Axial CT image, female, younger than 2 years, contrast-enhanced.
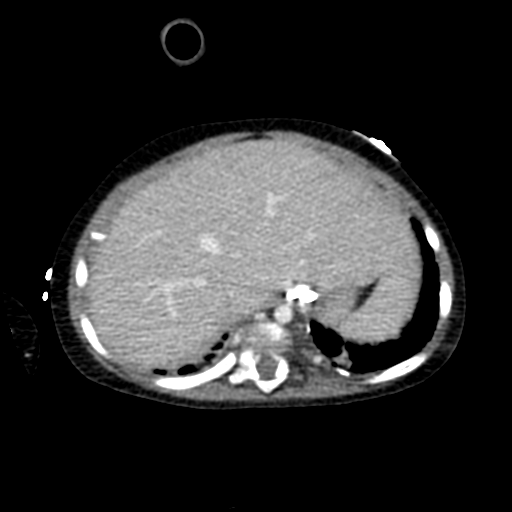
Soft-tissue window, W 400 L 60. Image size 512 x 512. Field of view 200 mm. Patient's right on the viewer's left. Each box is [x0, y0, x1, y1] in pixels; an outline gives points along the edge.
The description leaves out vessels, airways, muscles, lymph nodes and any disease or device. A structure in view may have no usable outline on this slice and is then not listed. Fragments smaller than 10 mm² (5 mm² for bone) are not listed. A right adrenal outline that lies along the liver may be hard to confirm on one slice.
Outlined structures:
- Spinal canal: [255, 353, 278, 378]
- Left lung: [314, 327, 338, 351]; outline 419,235 422,236 431,260 437,269 437,316 431,335 408,357 386,367 359,371 353,367 354,361 351,357 351,352 355,347 377,348 382,344 389,344 405,338 406,330 414,319 422,297 422,289 426,282 424,274 427,262 424,256 423,242
- Liver: outline 253,139 291,142 316,150 357,173 388,196 405,215 415,236 421,262 417,296 414,282 394,269 384,269 374,281 363,286 324,286 291,281 258,309 228,317 193,356 179,365 148,367 111,354 99,339 90,318 88,284 98,249 109,235 123,204 137,189 189,158 219,146
- Spleen: outline 388,271 407,278 413,285 415,302 410,317 394,335 387,339 361,341 345,336 340,332 338,326 368,296 382,274
- Stomach: outline 295,284 332,289 359,288 361,293 351,311 340,322 330,327 292,307 282,299 281,294 284,289
- Bones: [76, 260, 87, 285]; [81, 317, 106, 354]; [92, 232, 105, 239]; outline 230,353 234,355 235,361 227,370 218,376 197,385 184,389 173,389 161,386 156,383 157,380 162,378 186,377 200,374 212,368; outline 247,350 251,351 252,356 254,358 257,357 255,361 255,369 260,380 269,381 276,378 275,374 279,360 275,356 284,360 287,366 286,376 268,391 262,389 251,378 245,378 241,381 232,382 230,380 230,376 235,374 244,367 240,361 240,356 243,352; [261, 324, 282, 339]; outline 416,356 423,356 424,358 418,365 409,371 389,379 373,382 371,381 388,369; [426, 227, 439, 249]; [440, 282, 451, 316]
- Skin surface: outline 255,117 310,119 365,134 387,147 428,196 451,234 461,262 465,287 461,332 444,363 411,387 362,401 293,408 198,409 152,401 101,385 79,371 49,337 35,352 26,352 17,339 13,315 17,310 40,319 44,315 48,273 60,239 73,215 106,174 132,151 167,132 200,123